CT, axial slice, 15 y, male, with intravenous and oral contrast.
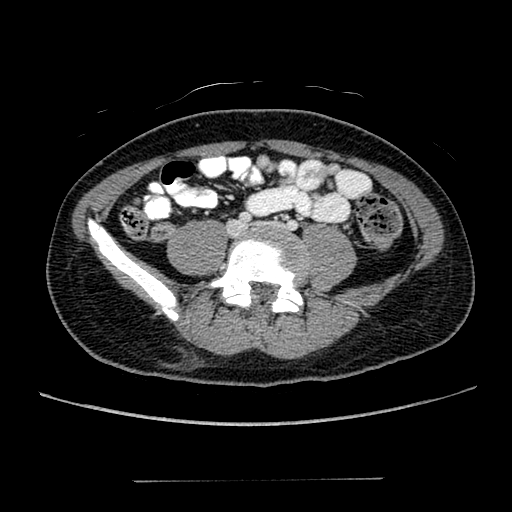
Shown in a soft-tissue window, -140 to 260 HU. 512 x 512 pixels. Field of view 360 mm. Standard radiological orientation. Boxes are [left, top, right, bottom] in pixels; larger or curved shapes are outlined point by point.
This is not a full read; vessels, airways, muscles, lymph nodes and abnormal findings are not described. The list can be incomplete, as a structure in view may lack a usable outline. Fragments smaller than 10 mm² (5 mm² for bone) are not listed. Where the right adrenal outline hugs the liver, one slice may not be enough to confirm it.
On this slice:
| Label | Position |
|---|---|
| Small intestine | outline 260,154 267,154 275,160 290,159 296,165 305,159 337,162 344,168 367,174 373,184 369,191 350,200 349,216 342,222 318,221 294,209 257,217 253,215 245,206 246,199 258,191 276,187 279,184 276,173 266,174 259,187 247,186 228,170 216,179 197,173 187,181 215,191 217,207 180,207 172,201 169,216 157,220 151,220 143,208 151,183 158,180 163,164 169,160 182,158 193,162 214,156 246,155 254,163 |
| Large intestine | outline 135,199 140,200 141,210 152,224 159,222 170,222 177,228 175,235 165,241 133,240 129,238 124,233 117,214 123,205 131,204; [354, 189, 403, 251] |
| Bones | outline 90,221 102,228 133,262 161,282 171,292 175,300 172,309 177,314 176,319 169,317 163,310 163,307 133,278 115,266 101,252 98,243 90,233 88,226; outline 251,239 264,243 279,252 278,263 293,275 292,287 302,300 296,311 275,311 272,308 280,288 276,283 251,280 249,282 250,302 246,305 229,303 223,295 223,289 220,286 212,285 226,272 234,248 |
| Skin surface | outline 238,108 306,110 348,122 396,146 435,180 461,221 475,278 469,313 452,337 422,354 361,375 270,387 206,385 139,375 102,363 79,346 60,321 46,280 46,262 54,224 69,190 105,156 161,124 200,112 |